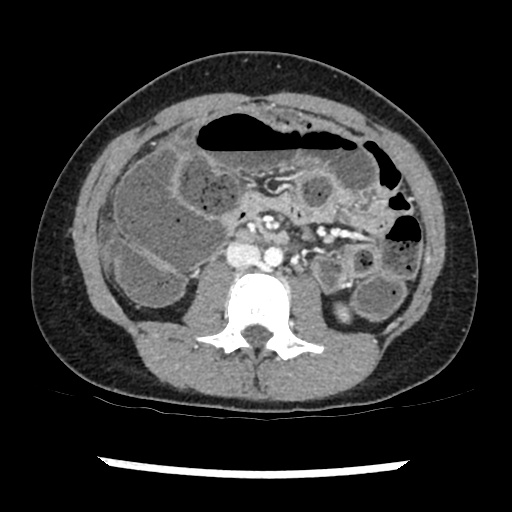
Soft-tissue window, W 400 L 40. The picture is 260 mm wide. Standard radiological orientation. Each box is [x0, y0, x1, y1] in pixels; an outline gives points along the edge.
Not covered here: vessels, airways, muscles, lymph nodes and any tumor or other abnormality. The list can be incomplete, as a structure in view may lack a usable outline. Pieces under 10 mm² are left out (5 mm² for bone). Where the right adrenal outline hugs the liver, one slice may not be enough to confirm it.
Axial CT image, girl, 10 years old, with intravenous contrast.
Anatomy:
[{"structure": "large intestine", "location": ["outline 114,236 123,238 181,276 186,284 186,291 182,298 171,305 156,308 137,303 125,295 108,272 104,260 106,243", "outline 249,104 274,106 317,116 350,131 355,136 355,139 321,128 309,130 292,128 283,130 252,113 236,111 221,114 203,122 191,143 176,145 172,141 172,134 178,128 193,120 215,112", "outline 375,275 395,277 401,280 406,286 406,293 397,307 387,317 378,321 369,320 359,315 353,308 351,302 353,291 366,279"]},
{"structure": "small intestine", "location": ["outline 236,113 249,114 280,132 319,130 353,142 364,136 386,150 403,174 400,189 423,229 423,251 417,276 406,279 383,271 371,272 344,280 331,294 323,292 314,278 310,264 314,256 341,259 348,244 378,243 351,225 355,210 366,209 381,198 376,186 360,193 348,206 338,204 328,221 299,226 279,211 266,210 240,223 225,246 211,259 184,271 171,267 127,238 118,226 115,213 116,190 125,174 149,155 166,135 174,146 188,146 195,141 203,124 with a hole 282,165 306,171 293,191 287,189 278,196 249,189 240,174 241,170 256,173"]},
{"structure": "spinal canal", "location": ["outline 250,326 260,326 266,329 270,333 270,336 266,342 261,345 252,345 249,343 244,338 242,333 247,327"]},
{"structure": "left kidney", "location": ["outline 335,300 343,300 347,304 352,315 352,322 350,324 342,324 336,319 332,311 331,305 331,303"]},
{"structure": "skeleton", "location": ["outline 246,274 266,274 281,283 288,296 290,331 303,341 322,346 320,353 303,351 283,359 275,350 266,347 273,332 257,322 246,325 240,331 248,345 230,352 198,339 218,334 225,328 228,323 227,303 231,288"]},
{"structure": "outer skin contour", "location": ["outline 231,51 296,54 350,74 409,115 447,160 465,197 473,227 477,296 471,325 461,347 452,360 427,381 385,401 324,411 243,413 185,407 125,397 98,388 67,367 44,339 32,306 32,256 44,207 64,166 94,126 133,92 184,63"]}]